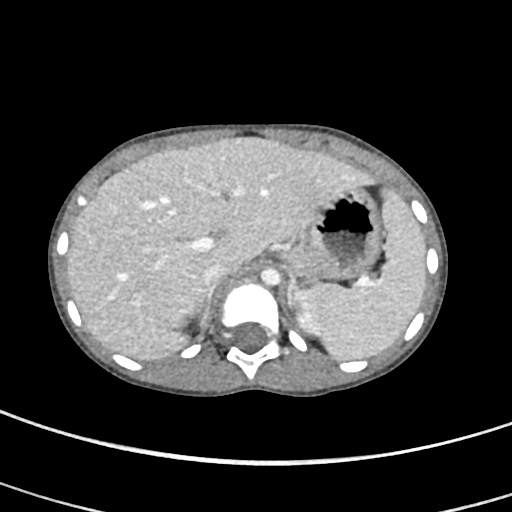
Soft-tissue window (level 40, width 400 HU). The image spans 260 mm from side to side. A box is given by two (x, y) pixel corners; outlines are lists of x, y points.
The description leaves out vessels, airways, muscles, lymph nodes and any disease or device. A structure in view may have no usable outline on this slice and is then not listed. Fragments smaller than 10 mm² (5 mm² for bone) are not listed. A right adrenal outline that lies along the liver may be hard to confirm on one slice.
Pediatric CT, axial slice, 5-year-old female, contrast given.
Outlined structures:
Spinal canal: (234, 324)-(265, 352). The liver is at outline (238, 137) (265, 138) (315, 152) (357, 168) (375, 181) (334, 192) (308, 213) (288, 238) (267, 244) (235, 270) (231, 271) (222, 264) (203, 270) (201, 277) (205, 289) (201, 305) (177, 327) (180, 334) (191, 339) (179, 351) (165, 358) (146, 360) (129, 357) (104, 346) (86, 328) (68, 274) (70, 237) (79, 215) (103, 182) (136, 160). Spleen: outline (382, 188) (398, 194) (421, 231) (425, 248) (423, 294) (406, 328) (385, 349) (360, 359) (336, 359) (327, 351) (321, 321) (307, 290) (324, 284) (360, 290) (382, 276) (387, 238) (382, 215). Stomach at outline (346, 188) (360, 188) (373, 200) (379, 218) (379, 251) (374, 261) (353, 277) (324, 278) (316, 272) (306, 251) (294, 246) (293, 241) (305, 220) (324, 202). Pancreas at (282, 248)-(315, 275). The right adrenal gland is at outline (212, 285) (215, 286) (211, 294) (209, 309) (204, 323) (201, 327) (200, 321) (207, 308) (207, 295). Left adrenal gland: (287, 273)-(298, 311). Left kidney at (293, 289)-(320, 336). The bones are at (57, 232)-(68, 254); (67, 301)-(80, 325); (113, 355)-(140, 370); (181, 344)-(200, 357); (223, 284)-(278, 332); outline (272, 341) (277, 345) (278, 354) (273, 358) (264, 360) (257, 367) (251, 378) (248, 377) (237, 363) (227, 358) (229, 351) (233, 347) (236, 347) (245, 354) (251, 355) (258, 352); (289, 331)-(306, 350); (340, 361)-(366, 372); (405, 313)-(423, 339); (412, 201)-(426, 222); (427, 249)-(438, 272). The skin surface is at outline (219, 123) (299, 123) (342, 130) (382, 151) (424, 191) (443, 231) (447, 278) (431, 329) (398, 366) (355, 387) (323, 395) (243, 391) (191, 397) (128, 383) (94, 362) (71, 337) (56, 309) (48, 274) (52, 226) (69, 192) (102, 157) (136, 136) (166, 128).